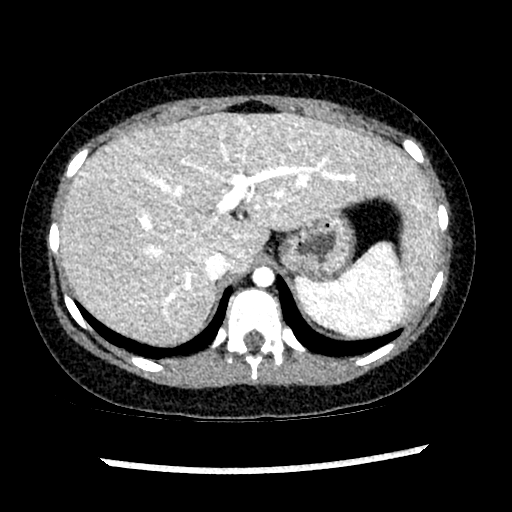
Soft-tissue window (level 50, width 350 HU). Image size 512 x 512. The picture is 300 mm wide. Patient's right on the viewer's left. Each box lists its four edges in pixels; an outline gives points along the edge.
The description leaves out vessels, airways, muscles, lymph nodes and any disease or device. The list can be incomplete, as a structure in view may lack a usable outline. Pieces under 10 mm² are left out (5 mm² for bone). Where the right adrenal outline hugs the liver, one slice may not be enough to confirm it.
Pediatric CT, axial slice, 9-year-old female, with intravenous contrast.
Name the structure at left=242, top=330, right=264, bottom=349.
Spinal canal.
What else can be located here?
- Right lung: outline (85, 312) (103, 327) (114, 332) (122, 338) (138, 344) (141, 349) (145, 346) (148, 346) (150, 348) (160, 348) (165, 351) (158, 357) (151, 357) (149, 355) (145, 355) (141, 351) (133, 347) (113, 343) (103, 335) (101, 335) (89, 323) (84, 315); outline (228, 290) (229, 293) (227, 303) (225, 306) (225, 312) (217, 328) (217, 332) (213, 336) (213, 338) (202, 347) (196, 347) (188, 351) (183, 351) (181, 349) (182, 346) (192, 341) (197, 336) (199, 336) (210, 325) (218, 311) (220, 303) (222, 301) (222, 297)
- Left lung: outline (280, 279) (285, 283) (301, 319) (320, 336) (336, 342) (361, 342) (363, 340) (383, 338) (392, 333) (394, 336) (386, 343) (358, 353) (329, 355) (327, 353) (315, 351) (307, 347) (294, 334) (293, 329) (284, 318) (282, 302) (280, 300) (280, 290) (278, 287)
- Liver: outline (226, 113) (281, 113) (318, 120) (382, 142) (415, 165) (433, 199) (438, 242) (429, 285) (420, 306) (407, 321) (399, 322) (406, 308) (400, 251) (401, 218) (398, 210) (383, 197) (334, 211) (294, 229) (271, 229) (257, 255) (243, 271) (232, 270) (222, 253) (212, 253) (204, 264) (206, 275) (215, 281) (211, 299) (196, 331) (180, 343) (157, 346) (128, 337) (101, 321) (82, 303) (66, 275) (60, 251) (64, 202) (81, 168) (99, 149) (121, 137) (190, 118)
- Spleen: outline (386, 241) (393, 244) (404, 285) (404, 306) (399, 320) (384, 331) (361, 337) (339, 333) (315, 321) (300, 302) (295, 278) (333, 282) (373, 245)
- Stomach: outline (335, 213) (341, 213) (348, 219) (355, 237) (354, 252) (346, 267) (327, 280) (312, 279) (286, 268) (279, 256) (284, 240)
- Right adrenal gland: left=203, top=294, right=215, bottom=321
- Skeleton: left=49, top=224, right=59, bottom=251; left=65, top=296, right=85, bottom=327; left=67, top=150, right=87, bottom=176; left=132, top=358, right=162, bottom=371; left=213, top=329, right=226, bottom=346; outline (252, 289) (262, 291) (273, 299) (276, 303) (281, 330) (289, 329) (303, 351) (295, 349) (282, 339) (281, 362) (277, 364) (271, 351) (263, 352) (261, 350) (265, 337) (255, 328) (243, 335) (242, 339) (246, 347) (244, 352) (228, 349) (228, 321) (231, 303) (233, 302) (231, 299) (246, 290); left=246, top=356, right=261, bottom=379; outline (388, 344) (392, 344) (392, 348) (380, 358) (363, 365) (359, 365) (356, 363) (359, 359) (364, 358); left=404, top=140, right=423, bottom=162; left=429, top=272, right=443, bottom=300; left=437, top=205, right=448, bottom=229
- Outer skin contour: outline (200, 71) (299, 72) (360, 82) (392, 97) (413, 112) (433, 132) (452, 159) (467, 191) (473, 214) (475, 257) (471, 282) (459, 316) (440, 350) (413, 380) (395, 393) (372, 403) (318, 417) (205, 421) (136, 411) (108, 403) (78, 384) (49, 351) (28, 307) (20, 270) (22, 217) (38, 170) (64, 133) (108, 96) (152, 78)